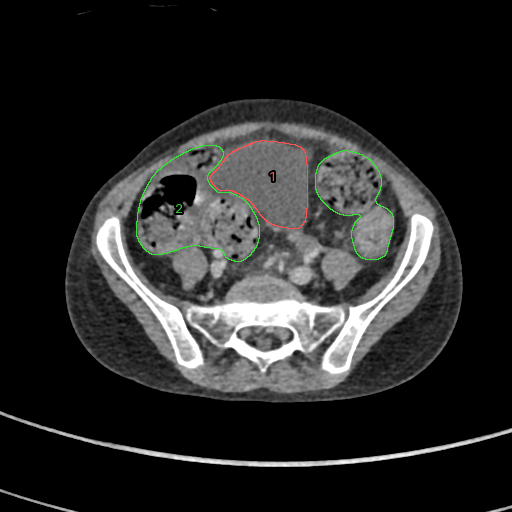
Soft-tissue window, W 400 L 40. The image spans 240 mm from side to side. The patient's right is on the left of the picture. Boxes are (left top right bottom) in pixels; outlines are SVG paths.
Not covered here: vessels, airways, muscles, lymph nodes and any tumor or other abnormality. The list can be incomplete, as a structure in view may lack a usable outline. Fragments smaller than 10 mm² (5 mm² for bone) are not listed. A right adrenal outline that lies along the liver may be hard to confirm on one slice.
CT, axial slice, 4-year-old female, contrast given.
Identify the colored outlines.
1: urinary bladder
2: large intestine
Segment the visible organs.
[{"structure": "large intestine", "location": ["outline M202 145H216L223 151L221 160L207 176L209 183L218 192H231L243 198L257 218V245L241 261L228 259L218 248L198 245L151 254L136 236L140 199L151 177L174 157Z", "outline M342 150L356 152L370 159L381 177L380 190L375 200L392 213L393 229L387 251L378 259L362 258L354 249L351 230L360 216L333 211L320 199L315 189L318 164Z"]},
{"structure": "urinary bladder", "location": ["outline M260 140L295 144L305 152L307 208L305 221L299 228L281 227L267 222L247 199L231 190L217 189L209 179L229 153Z"]},
{"structure": "bones", "location": ["outline M111 218L118 220L122 248L136 277L150 292L162 301L174 306L181 314L185 327L201 355L202 362L195 367L190 368L178 362L172 343L158 317L143 298L109 264L98 248V232L104 223Z", "outline M283 300H295L321 308L341 307L343 321L309 352L295 349L269 363L263 373L255 361L233 347L219 349L202 331L186 320V310L191 306L213 308L235 302L268 304Z with a hole M249 325L288 327L294 337L276 350L262 352L237 336L240 328Z", "outline M415 214L425 217L432 225L427 253L422 264L414 275L378 310L366 326L355 346L349 367L344 371L331 373L322 366L326 352L347 321L350 308L376 298L397 273L408 247L412 217Z"]},
{"structure": "skin surface", "location": ["outline M242 98L303 100L350 118L398 156L427 186L443 209L461 262L459 313L439 354L407 381L384 391L333 403L277 405L208 401L161 393L123 377L100 363L79 339L66 304V266L76 229L94 195L142 149L169 129L207 108Z"]}]